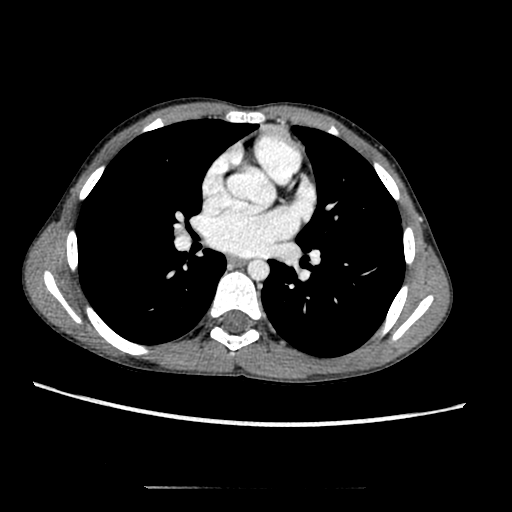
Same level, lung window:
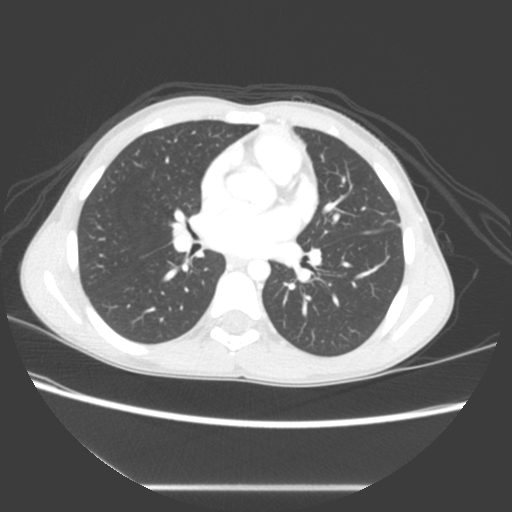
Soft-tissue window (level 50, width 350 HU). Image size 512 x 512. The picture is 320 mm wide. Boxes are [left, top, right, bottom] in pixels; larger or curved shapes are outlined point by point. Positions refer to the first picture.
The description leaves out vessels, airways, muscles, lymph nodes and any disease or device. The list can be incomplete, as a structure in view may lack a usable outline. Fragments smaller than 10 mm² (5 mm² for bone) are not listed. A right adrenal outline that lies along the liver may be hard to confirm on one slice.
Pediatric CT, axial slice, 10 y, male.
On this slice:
Right lung at outline 189,120 222,120 255,127 228,145 205,170 201,180 201,208 189,216 179,209 173,213 171,241 175,249 187,255 196,243 199,248 194,256 202,258 205,250 218,252 225,259 225,268 207,308 188,331 160,343 139,343 117,333 98,314 82,288 78,269 78,218 84,201 122,149 147,132 with a hole 187,257 190,261 188,270 184,272 181,264 with a hole 174,267 174,276 165,280 164,276. The heart is at outline 258,132 280,136 304,152 316,201 307,221 284,246 266,257 249,258 210,246 200,232 197,218 202,213 202,183 207,170 227,149. Vertebral canal: [223, 310, 248, 333]. Esophagus at [228, 256, 247, 268]. The thymus is at outline 267,123 281,124 287,126 291,134 300,142 301,145 297,144 283,135 267,130 258,130 258,127 260,125. Left lung at outline 297,126 334,136 353,149 373,169 399,214 405,264 401,284 376,329 359,346 330,357 313,355 286,340 272,324 262,302 262,289 270,274 271,260 291,268 300,282 307,282 313,273 310,267 314,268 322,261 322,253 317,247 305,251 296,241 318,205 316,176 306,145 294,131 with a hole 337,199 339,201 333,209 323,210 328,202 with a hole 375,266 378,267 373,272 358,277 with a hole 284,282 293,282 296,286 290,290 with a hole 305,295 310,298 303,314 301,308. Bone at outline 47,271 51,274 56,287 65,302 79,318 79,322 77,322 70,315 60,301 47,288 44,281 44,274; [66, 232, 77, 268]; outline 99,168 103,169 101,174 89,192 83,198 81,198 80,192 84,184 88,178; outline 88,308 91,309 117,335 133,344 141,346 146,351 140,354 131,354 122,351 112,345 94,327 88,316; [144, 118, 162, 130]; outline 217,327 228,335 234,336 242,336 248,331 254,330 258,333 258,337 250,343 232,350 225,344 211,336 211,331; [211, 272, 260, 319]; [229, 112, 263, 122]; [330, 128, 334, 133]; outline 375,164 382,167 395,182 399,192 399,197 397,199 390,193 378,175; outline 403,287 407,288 406,300 404,302 404,305 393,325 386,332 384,332 383,330 385,327 386,318 390,306; outline 428,296 431,296 432,300 426,310 398,338 394,339 393,335 395,332 408,319 419,304; [404, 228, 415, 263]. Body surface (skin) at outline 186,97 214,98 246,106 274,102 311,104 343,116 376,139 407,178 449,274 451,307 436,332 403,359 365,377 318,385 276,385 241,378 179,377 126,369 79,349 46,323 29,303 22,286 22,266 30,244 84,161 110,131 141,110.